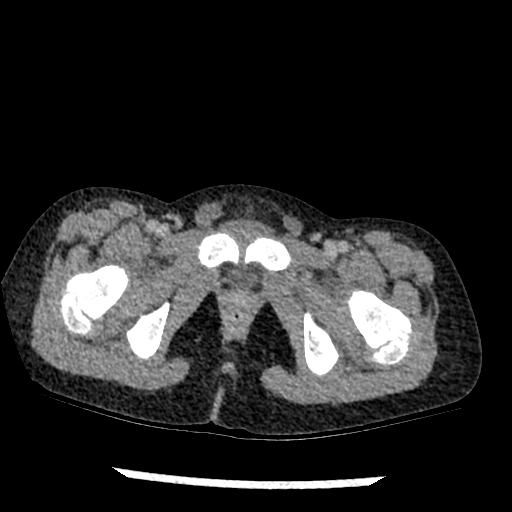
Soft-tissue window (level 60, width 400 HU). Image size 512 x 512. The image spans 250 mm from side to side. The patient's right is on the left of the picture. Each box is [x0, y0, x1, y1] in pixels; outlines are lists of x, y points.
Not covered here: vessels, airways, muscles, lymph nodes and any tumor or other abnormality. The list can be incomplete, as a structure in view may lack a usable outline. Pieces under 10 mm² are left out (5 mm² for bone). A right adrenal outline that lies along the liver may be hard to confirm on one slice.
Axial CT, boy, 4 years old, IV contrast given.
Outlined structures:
Bladder: [221, 264, 259, 288]
Rectum: [223, 309, 251, 340]
Prostate gland: [220, 288, 255, 308]
Gonads: [195, 202, 220, 228]; [283, 216, 302, 236]
Upper right femur: outline 112,264 123,267 129,273 129,282 123,295 97,318 94,332 91,335 82,336 72,332 65,325 61,313 61,296 64,287 77,275 93,272
Upper left femur: outline 355,290 373,293 386,304 397,308 409,321 411,338 407,351 401,360 389,365 378,365 372,361 373,350 356,327 348,306 347,295
Remaining bones: outline 166,302 169,304 169,308 159,346 152,355 147,358 142,358 138,356 130,347 130,343 127,338 127,332 135,325 141,316 152,313; [198, 233, 239, 267]; [245, 238, 290, 270]; [303, 313, 338, 375]
Body surface (skin): outline 229,184 277,190 337,217 399,220 431,234 451,258 477,324 481,364 470,390 447,405 368,425 304,435 260,435 210,425 171,425 135,419 69,399 38,383 22,358 1,300 1,275 42,213 65,195 89,187 121,188 173,199 204,188